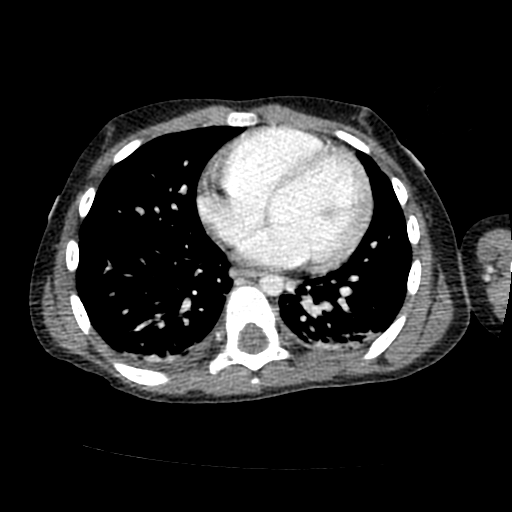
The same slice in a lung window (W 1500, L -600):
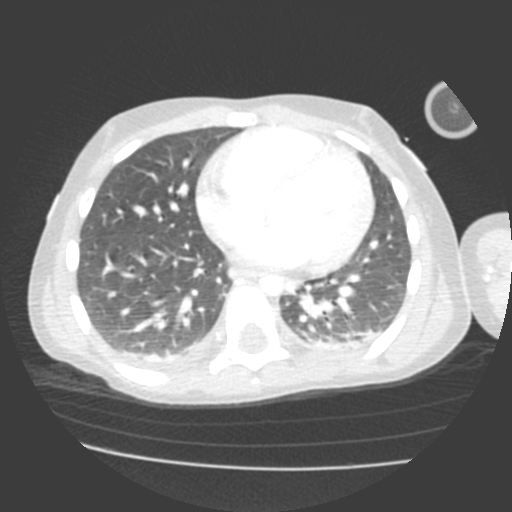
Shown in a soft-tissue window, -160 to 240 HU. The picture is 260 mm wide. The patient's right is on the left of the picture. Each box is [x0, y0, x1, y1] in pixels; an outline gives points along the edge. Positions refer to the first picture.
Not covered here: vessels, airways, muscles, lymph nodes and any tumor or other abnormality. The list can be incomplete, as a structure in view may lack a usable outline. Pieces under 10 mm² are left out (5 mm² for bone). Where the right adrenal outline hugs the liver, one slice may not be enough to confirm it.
Axial CT, female aged 5, with intravenous contrast.
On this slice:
- Spinal canal: [241, 325, 266, 352]
- Right lung: outline 222,126 239,131 209,156 195,185 195,210 199,222 205,235 222,252 227,277 231,281 227,290 220,294 223,303 219,314 202,337 185,346 173,340 170,348 159,351 146,351 144,341 136,341 128,348 113,345 90,319 76,279 80,263 80,230 98,190 117,164 149,142 168,134 with a hole 183,182 188,185 185,196 176,192 with a hole 135,205 141,205 146,213 140,217 133,210 with a hole 106,257 115,268 103,275 101,271 with a hole 199,261 203,263 204,272 194,277 193,270 with a hole 192,289 196,289 198,294 192,297 193,314 190,326 185,328 175,316 181,299 with a hole 162,308 167,312 164,317 167,323 161,331 152,326 141,332 126,331
- Left lung: outline 361,153 368,156 386,176 403,215 411,259 401,305 385,328 350,329 328,335 318,333 311,323 306,329 293,329 282,317 282,296 299,298 303,311 299,316 300,322 325,319 329,329 335,309 346,314 352,312 348,299 354,293 350,284 360,279 357,273 350,273 337,288 334,302 325,298 315,301 309,282 323,278 348,263 370,227 375,200 370,177 359,156
- Heart: outline 268,125 291,127 329,138 352,152 365,171 371,191 367,229 354,251 327,272 287,275 241,264 218,247 200,216 198,191 209,160 246,130
- Esophagus: [243, 270, 254, 280]
- Bones: [66, 241, 78, 269]; outline 72,296 76,296 79,299 87,315 89,325 86,332 84,332 79,326 73,313 71,305; [79, 188, 94, 215]; [114, 140, 139, 161]; outline 116,364 123,364 135,368 157,372 165,380 162,383 156,385 141,384 122,375 117,369; outline 247,286 259,290 273,310 273,326 277,334 277,341 274,344 283,349 287,355 281,359 270,360 257,369 251,369 241,363 231,363 212,373 210,364 227,347 226,321 230,297 238,288 with a hole 248,322 254,322 261,327 273,345 257,354 241,352 236,347 238,332; [228, 112, 257, 125]; [252, 379, 257, 383]; [336, 131, 368, 152]; outline 401,317 404,319 403,325 388,346 376,356 372,358 367,358 365,356 369,352 372,344 376,339; [392, 178, 407, 204]; [407, 216, 420, 243]; [407, 261, 421, 293]
- Skin surface: outline 266,96 314,96 356,104 374,112 419,161 456,227 467,228 492,216 510,220 510,304 501,320 493,327 471,327 440,359 398,379 307,389 233,403 166,403 143,399 49,353 38,339 30,317 28,296 32,269 50,211 88,143 112,119 156,102 182,98 238,101